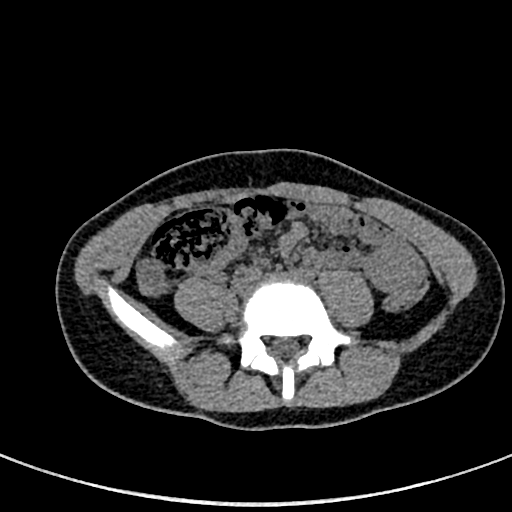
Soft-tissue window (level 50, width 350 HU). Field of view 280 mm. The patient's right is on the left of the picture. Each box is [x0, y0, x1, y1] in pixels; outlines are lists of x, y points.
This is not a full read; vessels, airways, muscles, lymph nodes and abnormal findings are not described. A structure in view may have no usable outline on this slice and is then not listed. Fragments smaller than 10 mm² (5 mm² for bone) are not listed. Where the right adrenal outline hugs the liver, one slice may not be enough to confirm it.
Pediatric CT, axial slice, 13-year-old girl.
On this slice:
[{"structure": "large intestine", "location": ["outline 253,194 303,202 307,210 304,215 288,217 257,237 234,239 213,257 206,271 181,280 169,293 157,296 141,293 136,264 146,253 149,238 159,224 186,210 228,206", "outline 428,275 431,276 431,284 424,297 417,304 405,311 395,313 389,312 382,307 382,302 388,295 400,289 415,288"], "area": "26.9 cm²"},
{"structure": "small intestine", "location": ["outline 241,239 246,239 254,249 266,256 271,262 271,267 264,270 256,278 239,275 225,283 219,283 206,277 205,276 210,271 215,258 229,245", "outline 296,219 301,221 311,232 296,243 288,257 284,257 278,249 276,239 279,234 286,232 289,229 291,222", "outline 316,204 349,208 386,226 420,255 427,264 427,273 415,285 383,292 354,267 303,265 301,260 306,248 324,249 340,238 338,233 310,219 310,208"], "area": "25.8 cm²"},
{"structure": "bones", "location": ["outline 110,288 142,316 169,335 174,340 173,342 170,345 165,344 161,347 146,340 137,332 127,326 119,318 112,307 109,295", "outline 274,283 302,285 312,290 319,298 331,326 349,338 348,343 339,343 333,348 330,364 325,365 320,360 316,365 299,369 298,360 308,351 312,339 309,334 301,333 259,336 265,352 275,362 276,373 267,373 250,364 242,365 240,340 248,329 244,318 247,304 257,290", "[282, 367, 294, 399]"]},
{"structure": "skin surface", "location": ["outline 272,148 306,150 338,160 445,212 481,237 501,270 505,303 489,351 468,375 421,401 342,425 250,431 140,407 102,389 81,370 68,349 56,308 58,264 74,232 96,213 170,168 222,152"]}]